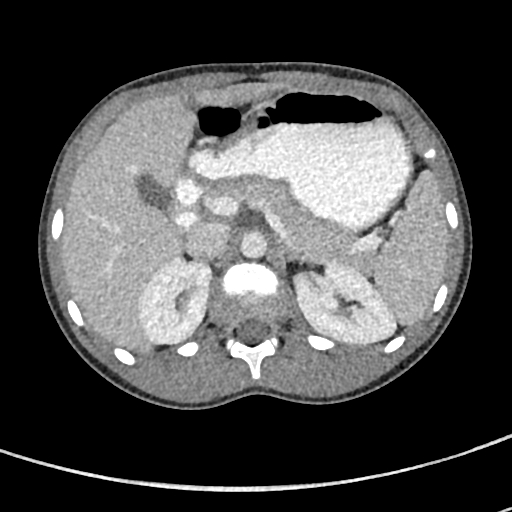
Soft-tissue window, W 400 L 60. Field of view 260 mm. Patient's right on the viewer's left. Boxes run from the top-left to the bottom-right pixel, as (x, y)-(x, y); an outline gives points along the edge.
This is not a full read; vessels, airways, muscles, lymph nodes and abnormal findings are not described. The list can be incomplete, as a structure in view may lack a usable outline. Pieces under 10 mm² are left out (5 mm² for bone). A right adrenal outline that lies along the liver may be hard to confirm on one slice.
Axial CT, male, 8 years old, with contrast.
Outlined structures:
[{"structure": "liver", "location": ["outline (262, 82) (284, 86) (244, 103) (219, 106) (209, 102) (197, 109) (183, 166) (171, 187) (148, 170) (133, 175) (137, 199) (162, 214) (173, 228) (184, 234) (183, 249) (180, 255) (161, 264) (137, 295) (137, 320) (151, 350) (146, 354) (136, 353) (104, 338) (93, 329) (78, 307) (62, 258) (68, 196) (80, 166) (109, 125) (137, 104)"]},
{"structure": "gallbladder", "location": ["(134, 172)-(172, 211)"]},
{"structure": "right kidney", "location": ["outline (176, 260) (200, 262) (210, 268) (205, 311) (199, 325) (187, 338) (176, 343) (155, 343) (148, 339) (140, 322) (140, 294) (148, 280) (160, 268)"]},
{"structure": "duodenum", "location": ["(169, 173)-(205, 229)"]},
{"structure": "stomach", "location": ["outline (293, 91) (341, 92) (361, 96) (382, 109) (400, 130) (411, 154) (411, 180) (399, 202) (372, 225) (354, 231) (319, 218) (294, 198) (284, 180) (276, 177) (237, 174) (206, 180) (187, 168) (186, 159) (194, 148) (231, 137) (254, 114) (280, 95)"]},
{"structure": "large intestine", "location": ["(198, 105)-(240, 138)"]},
{"structure": "pancreas", "location": ["outline (234, 177) (261, 177) (280, 181) (286, 185) (290, 199) (304, 211) (322, 222) (359, 234) (350, 244) (349, 253) (354, 256) (368, 250) (374, 252) (375, 261) (371, 276) (366, 276) (347, 263) (324, 261) (303, 252) (266, 200) (254, 198) (244, 201) (231, 194) (216, 197) (208, 194) (207, 184)"]},
{"structure": "spinal canal", "location": ["(238, 319)-(267, 343)"]},
{"structure": "left kidney", "location": ["outline (331, 264) (342, 264) (355, 270) (372, 286) (395, 320) (396, 328) (390, 336) (372, 343) (351, 343) (323, 335) (309, 323) (298, 305) (293, 276) (307, 271) (323, 276) (325, 267)"]},
{"structure": "spleen", "location": ["outline (425, 170) (435, 177) (443, 200) (445, 266) (427, 310) (414, 323) (402, 325) (376, 287) (376, 263) (379, 254) (389, 246) (397, 222) (406, 214) (405, 201) (409, 192)"]},
{"structure": "bones", "location": ["(52, 211)-(63, 237)", "(68, 302)-(82, 324)", "(115, 348)-(133, 363)", "(179, 342)-(197, 355)", "(223, 264)-(277, 295)", "outline (271, 339) (274, 339) (276, 341) (274, 351) (273, 353) (265, 356) (261, 360) (259, 365) (259, 375) (257, 377) (254, 377) (252, 375) (248, 363) (239, 357) (235, 357) (228, 348) (228, 343) (230, 341) (238, 342) (245, 346) (253, 348)", "(309, 336)-(332, 349)", "(386, 337)-(403, 351)", "(434, 287)-(447, 309)", "(446, 204)-(457, 226)"]},
{"structure": "skin surface", "location": ["outline (231, 62) (319, 62) (382, 76) (415, 100) (434, 123) (453, 156) (471, 223) (471, 264) (463, 296) (434, 345) (401, 375) (365, 395) (328, 404) (307, 404) (256, 395) (204, 409) (156, 405) (118, 388) (86, 363) (69, 343) (50, 309) (40, 275) (38, 229) (52, 170) (75, 127) (102, 98) (132, 80) (181, 66)"]}]